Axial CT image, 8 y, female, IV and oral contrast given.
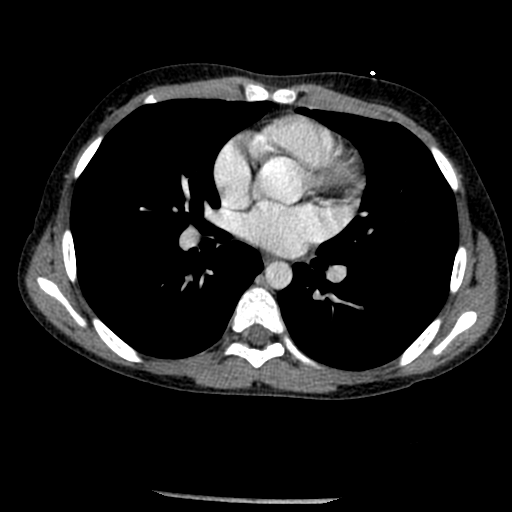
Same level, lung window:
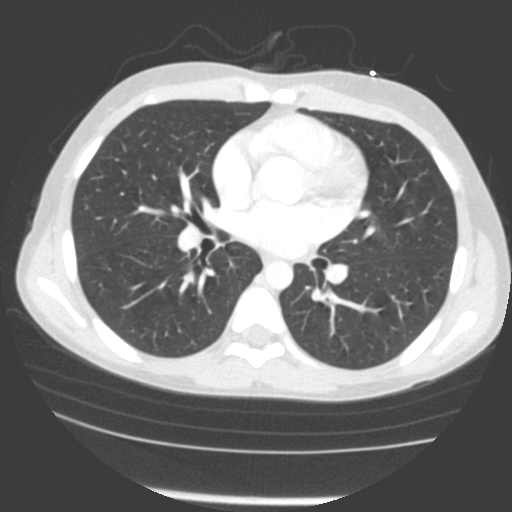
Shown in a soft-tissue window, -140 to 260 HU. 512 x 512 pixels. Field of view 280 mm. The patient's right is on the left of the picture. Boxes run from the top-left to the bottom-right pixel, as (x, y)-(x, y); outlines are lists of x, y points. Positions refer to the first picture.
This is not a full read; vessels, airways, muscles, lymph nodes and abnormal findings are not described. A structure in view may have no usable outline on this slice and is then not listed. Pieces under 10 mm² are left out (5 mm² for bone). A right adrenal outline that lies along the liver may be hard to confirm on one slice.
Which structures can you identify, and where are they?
The right lung is at outline (168, 100) (270, 103) (258, 119) (233, 134) (217, 152) (211, 176) (219, 205) (213, 207) (205, 198) (201, 203) (203, 219) (226, 232) (231, 240) (255, 250) (263, 266) (239, 296) (221, 335) (209, 346) (185, 357) (158, 357) (144, 353) (126, 342) (99, 317) (86, 299) (78, 279) (70, 224) (76, 184) (104, 138) (138, 108) with a hole (180, 173) (191, 176) (192, 200) (188, 213) (183, 211) with a hole (141, 205) (158, 210) (159, 213) (139, 212) (138, 208) with a hole (188, 223) (205, 235) (214, 234) (222, 245) (217, 248) (210, 238) (203, 238) (199, 252) (196, 248) (184, 252) (177, 245) (177, 237) with a hole (206, 267) (214, 274) (206, 277) (199, 290) (197, 280) with a hole (189, 272) (194, 275) (194, 281) (181, 292) (179, 288) (183, 277). The heart is at outline (278, 113) (298, 114) (324, 125) (347, 141) (363, 163) (361, 197) (351, 216) (320, 246) (296, 255) (265, 251) (237, 235) (227, 221) (213, 172) (216, 158) (238, 133). The spinal canal is at (246, 324)-(268, 345). Esophagus at (261, 251)-(284, 263). Left lung at outline (303, 109) (351, 114) (398, 124) (428, 150) (453, 195) (457, 247) (445, 300) (424, 329) (398, 355) (373, 367) (344, 369) (319, 361) (293, 339) (282, 316) (278, 296) (292, 282) (294, 265) (306, 264) (312, 270) (312, 261) (318, 256) (321, 244) (338, 235) (355, 218) (366, 218) (370, 214) (361, 208) (368, 171) (360, 150) (348, 137) (303, 113) with a hole (328, 262) (343, 263) (348, 267) (347, 276) (339, 284) (325, 279) (323, 270) with a hole (316, 287) (323, 291) (330, 289) (343, 299) (362, 303) (367, 309) (360, 312) (337, 304) (332, 334) (329, 322) (331, 309) (311, 298). Bones at outline (38, 278) (44, 278) (49, 280) (57, 287) (72, 309) (83, 320) (83, 325) (79, 324) (75, 320) (67, 308) (58, 299) (50, 295) (40, 287) (38, 283); (62, 232)-(75, 279); outline (98, 138) (100, 138) (100, 141) (95, 151) (80, 173) (78, 175) (75, 175) (76, 166) (83, 153); outline (95, 321) (101, 322) (125, 343) (133, 351) (134, 355) (138, 360) (130, 361) (117, 354) (109, 347) (99, 335) (94, 325); outline (275, 343) (279, 343) (282, 346) (283, 353) (281, 355) (277, 355) (267, 359) (257, 367) (252, 365) (247, 359) (240, 355) (234, 353) (226, 353) (226, 351) (232, 344) (239, 344) (249, 349) (262, 351) (266, 349) (269, 345); (233, 288)-(283, 331); (246, 85)-(267, 99); (273, 90)-(294, 102); outline (286, 339) (288, 339) (297, 351) (305, 358) (305, 361) (297, 357) (288, 348) (286, 344); outline (435, 321) (438, 321) (439, 324) (437, 331) (431, 341) (409, 363) (404, 365) (402, 364) (402, 359) (406, 350); outline (433, 149) (436, 149) (440, 152) (451, 166) (457, 180) (457, 187) (452, 187) (445, 177) (436, 161) (432, 150); outline (468, 311) (472, 311) (476, 314) (475, 321) (468, 328) (461, 331) (453, 337) (439, 353) (435, 354) (433, 352) (434, 349) (448, 336) (460, 316); (451, 248)-(466, 290). Skin surface: outline (188, 63) (223, 64) (266, 74) (358, 74) (405, 86) (430, 101) (451, 125) (471, 158) (491, 199) (510, 252) (510, 299) (492, 339) (460, 365) (408, 387) (369, 397) (321, 400) (195, 393) (153, 385) (90, 361) (46, 331) (22, 299) (18, 264) (54, 165) (83, 120) (115, 87) (147, 70).